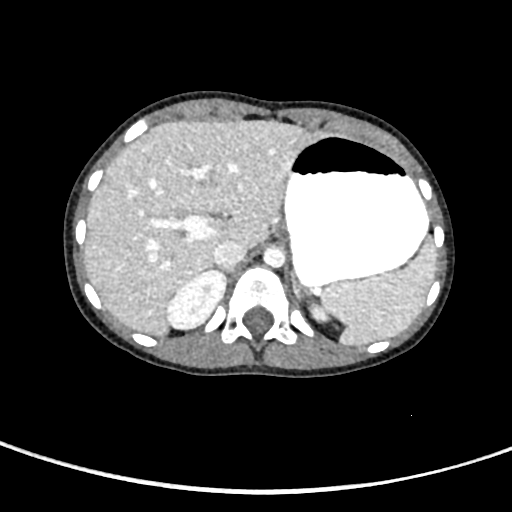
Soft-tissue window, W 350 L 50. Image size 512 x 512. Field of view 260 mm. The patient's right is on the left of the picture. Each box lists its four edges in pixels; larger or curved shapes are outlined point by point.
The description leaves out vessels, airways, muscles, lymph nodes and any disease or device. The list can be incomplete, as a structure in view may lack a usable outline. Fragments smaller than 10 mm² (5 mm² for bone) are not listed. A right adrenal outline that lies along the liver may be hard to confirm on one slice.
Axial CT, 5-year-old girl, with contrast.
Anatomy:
| Label | Position |
|---|---|
| Liver | outline (246, 121) (278, 122) (325, 133) (306, 142) (291, 157) (280, 207) (269, 222) (266, 237) (249, 249) (234, 239) (219, 243) (212, 251) (212, 266) (183, 283) (168, 300) (164, 318) (169, 332) (154, 336) (136, 331) (120, 321) (104, 304) (92, 285) (84, 260) (87, 211) (106, 169) (122, 150) (162, 124) |
| Right kidney | left=166, top=271, right=225, bottom=329 |
| Spinal canal | left=243, top=307, right=272, bottom=333 |
| Stomach | outline (326, 135) (355, 138) (394, 158) (407, 171) (419, 192) (427, 213) (428, 227) (414, 253) (395, 269) (309, 286) (298, 278) (294, 270) (284, 215) (285, 190) (295, 155) (308, 143) |
| Left adrenal gland | left=290, top=270, right=310, bottom=303 |
| Left kidney | left=308, top=302, right=330, bottom=323 |
| Spleen | outline (429, 235) (435, 250) (434, 274) (414, 319) (401, 332) (384, 339) (365, 344) (341, 342) (344, 325) (323, 306) (323, 289) (331, 284) (403, 269) (417, 256) |
| Skeleton | left=75, top=220, right=85, bottom=243; left=84, top=284, right=100, bottom=308; left=88, top=170, right=102, bottom=190; left=124, top=120, right=146, bottom=141; left=133, top=333, right=156, bottom=346; outline (257, 267) (273, 273) (283, 288) (288, 303) (287, 325) (296, 335) (293, 343) (285, 343) (275, 337) (264, 338) (274, 324) (274, 317) (262, 305) (252, 306) (242, 316) (242, 323) (250, 333) (250, 338) (239, 335) (233, 341) (226, 343) (222, 339) (222, 332) (226, 326) (225, 318) (211, 331) (205, 329) (218, 306) (221, 306) (226, 314) (228, 313) (230, 299) (239, 279) (248, 270); left=290, top=310, right=313, bottom=336; left=368, top=341, right=388, bottom=352; left=419, top=180, right=431, bottom=199; left=427, top=282, right=439, bottom=305; left=434, top=226, right=443, bottom=246 |
| Outer skin contour | outline (194, 91) (233, 92) (266, 100) (315, 100) (342, 104) (377, 116) (412, 143) (429, 166) (443, 194) (454, 243) (453, 275) (447, 298) (431, 328) (414, 346) (383, 363) (337, 375) (194, 375) (154, 365) (124, 351) (104, 338) (86, 320) (70, 290) (64, 260) (64, 216) (74, 183) (99, 146) (130, 116) (163, 98) |